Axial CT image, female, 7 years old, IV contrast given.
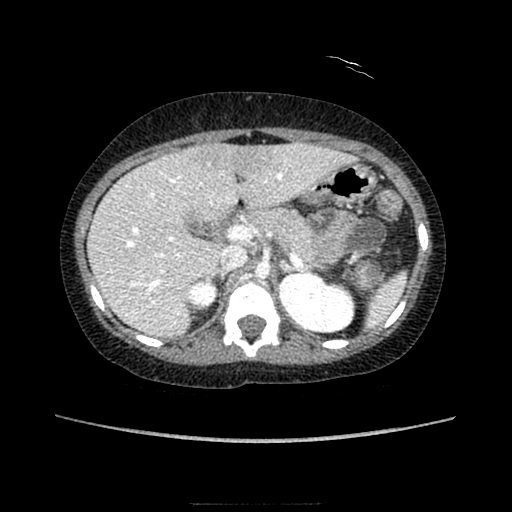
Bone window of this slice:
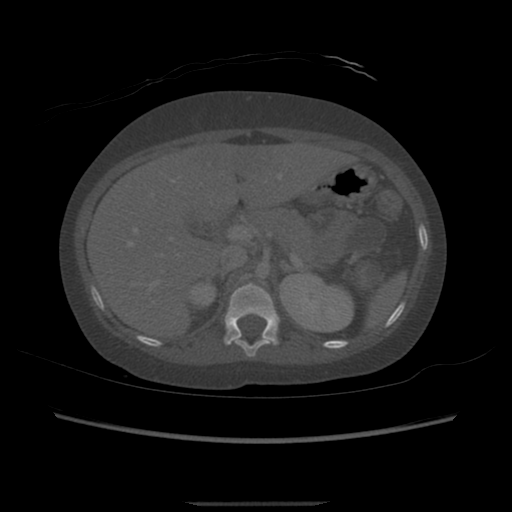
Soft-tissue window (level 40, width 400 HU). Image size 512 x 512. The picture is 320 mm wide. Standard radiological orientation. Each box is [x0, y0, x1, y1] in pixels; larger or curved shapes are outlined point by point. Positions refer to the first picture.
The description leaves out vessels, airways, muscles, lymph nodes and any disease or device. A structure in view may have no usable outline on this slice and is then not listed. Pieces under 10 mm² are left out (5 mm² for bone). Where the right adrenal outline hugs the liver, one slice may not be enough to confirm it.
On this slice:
- Spinal canal: outline 244,317 256,317 261,319 264,322 262,330 253,337 247,336 238,324 239,321
- Liver: outline 210,144 309,144 358,159 324,174 278,204 253,206 240,199 228,213 210,222 203,221 193,212 188,213 183,218 186,230 199,239 218,244 219,259 213,270 185,288 186,330 169,338 150,335 125,323 104,297 88,258 90,225 100,202 122,176 166,154
- Gallbladder: outline 189,214 195,215 201,221 203,225 203,231 201,234 198,235 192,232 185,224 185,219
- Spleen: outline 404,267 406,272 405,286 394,307 387,316 376,326 369,329 364,329 363,323 366,304 373,293
- Stomach: outline 354,163 368,165 376,175 376,184 369,196 356,201 328,202 316,206 308,206 302,201 300,195 308,187 329,173
- Pancreas: outline 269,208 286,208 296,212 307,224 317,249 325,262 323,264 311,264 299,256 271,231 259,231 254,226 249,216 254,211
- Small intestine: outline 324,208 342,209 358,217 379,220 386,230 384,241 371,251 345,252 338,260 333,263 330,262 321,252 306,220 313,212
- Large intestine: outline 362,258 368,259 376,264 382,270 383,273 383,278 380,283 364,299 360,297 348,283 348,274 351,268 358,260; outline 385,188 390,188 394,190 402,200 401,211 396,219 391,219 383,216 379,213 376,207 375,196 379,191
- Right adrenal gland: [206, 265, 230, 281]
- Left adrenal gland: [280, 259, 294, 273]
- Right kidney: outline 198,281 208,281 212,283 215,287 216,295 214,300 209,305 204,307 197,306 191,303 188,296 190,288
- Left kidney: outline 295,273 313,274 325,283 339,286 347,291 353,303 351,321 342,329 332,332 310,331 297,324 284,309 279,296 282,280
- Skeleton: [91, 286, 104, 309]; [136, 335, 161, 346]; outline 249,282 263,288 270,295 275,312 279,318 276,331 278,342 275,345 269,343 260,346 253,356 248,356 242,347 233,341 229,344 224,342 227,332 224,317 229,305 230,296 237,288 with a hole 248,313 256,314 266,321 266,326 261,334 262,338 251,346 239,339 241,332 237,326 237,320; [323, 340, 347, 348]; [385, 302, 404, 326]; [418, 224, 427, 249]
- Outer skin contour: outline 222,91 291,94 348,108 385,130 425,177 437,202 445,234 443,280 437,302 422,333 392,363 370,373 314,383 253,384 228,390 192,389 155,383 128,372 100,354 82,331 68,301 60,267 62,223 78,182 104,148 140,116 174,100